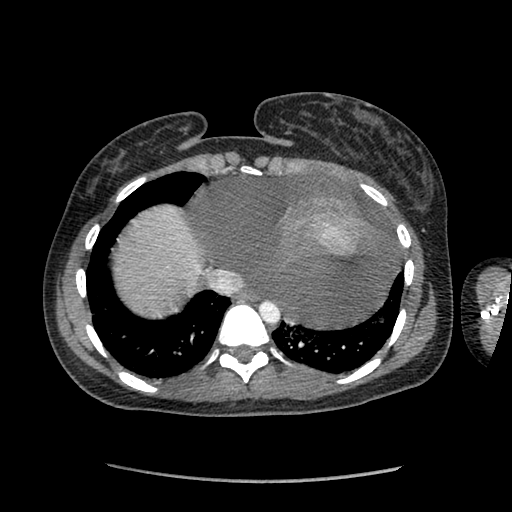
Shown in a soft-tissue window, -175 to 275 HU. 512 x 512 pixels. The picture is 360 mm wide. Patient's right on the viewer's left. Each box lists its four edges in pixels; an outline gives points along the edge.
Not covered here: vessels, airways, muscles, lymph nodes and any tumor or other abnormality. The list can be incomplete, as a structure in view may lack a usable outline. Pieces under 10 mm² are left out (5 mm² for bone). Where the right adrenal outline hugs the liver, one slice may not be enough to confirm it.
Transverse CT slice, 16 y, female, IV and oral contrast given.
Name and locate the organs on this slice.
Right breast: outline (184, 111) (195, 111) (206, 118) (207, 127) (200, 137) (134, 174) (88, 218) (80, 222) (67, 219) (65, 209) (79, 176) (105, 146) (147, 120)
Right lung: outline (176, 172) (200, 174) (203, 179) (185, 202) (160, 201) (140, 209) (129, 218) (109, 247) (104, 275) (119, 302) (132, 315) (149, 322) (163, 322) (181, 314) (197, 294) (206, 290) (228, 303) (209, 349) (199, 360) (179, 372) (147, 375) (133, 365) (124, 364) (100, 338) (94, 325) (95, 313) (88, 299) (86, 272) (98, 235) (121, 202) (144, 184) with a hole (192, 330) (196, 333) (194, 345) (183, 347) (182, 354) (174, 356) (171, 352) (182, 339) (188, 339)
Liver: outline (161, 204) (173, 204) (183, 213) (201, 253) (203, 271) (195, 292) (179, 311) (170, 317) (152, 319) (135, 313) (122, 301) (114, 284) (112, 262) (116, 243) (128, 222) (141, 211)
Vertebral canal: left=232, top=345, right=254, bottom=360
Esophagus: left=235, top=291, right=257, bottom=301
Left breast: outline (302, 92) (355, 98) (387, 111) (408, 126) (424, 144) (441, 174) (445, 202) (440, 213) (433, 218) (415, 215) (369, 175) (271, 139) (257, 129) (254, 115) (260, 103) (275, 96)
Left lung: outline (399, 274) (403, 277) (404, 287) (391, 333) (382, 347) (360, 366) (347, 372) (328, 373) (289, 359) (274, 343) (272, 332) (282, 322) (291, 326) (325, 330) (353, 326) (363, 321) (383, 304) (392, 282)
Heart: outline (318, 193) (335, 194) (349, 199) (359, 208) (363, 221) (363, 238) (356, 252) (345, 262) (326, 269) (308, 268) (293, 262) (281, 251) (275, 236) (280, 211) (296, 198)
Bone: left=75, top=269, right=85, bottom=297; outline (95, 225) (99, 227) (99, 230) (91, 247) (86, 248) (86, 236); outline (87, 325) (90, 325) (96, 333) (105, 352) (104, 356) (97, 350) (87, 336) (85, 329); outline (141, 177) (145, 179) (140, 185) (124, 198) (119, 201) (116, 200) (118, 194) (128, 184); outline (120, 372) (127, 372) (156, 388) (156, 390) (154, 392) (145, 392) (133, 388) (124, 383) (120, 379); left=208, top=350, right=218, bottom=362; left=219, top=305, right=268, bottom=346; outline (259, 351) (262, 351) (267, 356) (267, 363) (257, 368) (250, 375) (246, 382) (237, 372) (231, 368) (224, 367) (221, 365) (219, 361) (220, 357) (226, 353) (234, 357) (239, 363) (247, 364); left=241, top=166, right=261, bottom=175; left=271, top=348, right=282, bottom=360; outline (376, 358) (379, 359) (379, 364) (369, 373) (347, 383) (338, 383) (338, 380) (351, 375) (362, 366); outline (362, 184) (368, 185) (377, 190) (386, 199) (387, 203) (383, 205) (368, 195) (362, 188); outline (402, 310) (405, 311) (406, 315) (405, 323) (397, 339) (392, 344) (389, 345) (396, 320); left=397, top=224, right=410, bottom=247; left=404, top=260, right=414, bottom=284
Body surface (skin): outline (296, 92) (329, 92) (366, 101) (400, 120) (422, 141) (443, 180) (449, 263) (456, 283) (485, 260) (497, 257) (511, 259) (510, 298) (489, 356) (485, 359) (474, 356) (457, 334) (440, 366) (423, 383) (359, 405) (299, 415) (203, 417) (140, 411) (108, 405) (85, 392) (68, 375) (54, 353) (42, 305) (44, 269) (50, 245) (70, 193) (85, 166) (121, 133) (167, 114) (199, 111) (207, 118) (206, 125) (212, 134) (245, 136) (253, 130) (255, 113) (262, 102)